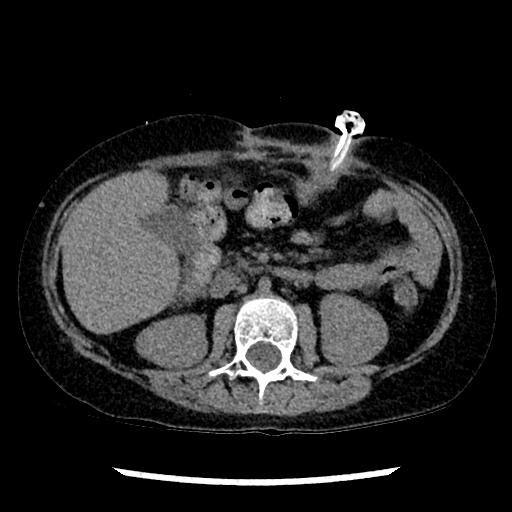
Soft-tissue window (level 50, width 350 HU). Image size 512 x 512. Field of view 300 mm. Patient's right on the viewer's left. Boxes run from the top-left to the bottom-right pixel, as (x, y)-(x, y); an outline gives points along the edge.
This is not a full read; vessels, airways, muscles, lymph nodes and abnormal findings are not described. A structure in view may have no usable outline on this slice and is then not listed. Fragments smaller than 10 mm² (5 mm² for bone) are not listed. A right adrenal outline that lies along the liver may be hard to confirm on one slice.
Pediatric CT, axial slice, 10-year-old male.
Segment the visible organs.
Vertebral canal: outline (258, 342) (267, 342) (273, 345) (279, 351) (280, 360) (277, 366) (270, 370) (263, 371) (256, 368) (248, 360) (246, 356) (248, 350) (251, 346)
Liver: outline (139, 170) (157, 172) (168, 182) (165, 200) (138, 214) (134, 220) (141, 232) (173, 251) (180, 270) (179, 285) (173, 298) (157, 312) (115, 331) (97, 333) (77, 319) (66, 297) (62, 269) (65, 229) (77, 207) (96, 189) (110, 180)
Gallbladder: outline (163, 206) (176, 207) (196, 228) (200, 240) (199, 245) (194, 251) (188, 253) (180, 252) (154, 235) (143, 231) (138, 226) (136, 218) (139, 215)
Stomach: outline (328, 158) (342, 160) (345, 163) (345, 169) (331, 189) (322, 190) (313, 202) (307, 206) (304, 206) (296, 194) (294, 183) (298, 180) (305, 181) (308, 178) (309, 167) (312, 161) (316, 159)
Pancreas: outline (229, 249) (238, 250) (251, 256) (262, 266) (260, 273) (253, 278) (240, 278) (234, 275) (224, 265) (224, 257)
Duodenum: outline (191, 255) (195, 256) (196, 258) (193, 274) (199, 282) (203, 284) (211, 283) (214, 280) (217, 273) (223, 269) (228, 270) (236, 278) (231, 288) (225, 295) (220, 297) (208, 295) (199, 296) (196, 294) (194, 288) (184, 281) (182, 274) (183, 264) (186, 258); outline (275, 267) (288, 267) (297, 270) (308, 271) (312, 274) (312, 277) (311, 280) (308, 282) (287, 279) (280, 277) (270, 271)
Small bowel: outline (298, 228) (302, 228) (308, 231) (322, 229) (325, 230) (325, 241) (322, 244) (295, 243) (290, 239) (290, 236) (292, 232); outline (378, 188) (400, 190) (407, 194) (437, 232) (443, 250) (433, 284) (424, 287) (411, 272) (387, 264) (380, 273) (381, 287) (371, 295) (358, 289) (322, 289) (313, 279) (321, 268) (343, 262) (367, 263) (385, 248) (408, 243) (412, 239) (408, 227) (395, 216) (387, 222) (380, 222) (360, 214) (335, 227) (324, 222) (342, 214)
Large bowel: outline (183, 284) (188, 285) (192, 288) (195, 300) (182, 307) (173, 309) (170, 305) (175, 298) (179, 288); outline (231, 169) (243, 174) (243, 184) (250, 195) (258, 183) (272, 182) (298, 200) (300, 212) (290, 225) (257, 229) (246, 222) (242, 210) (233, 210) (222, 203) (226, 226) (216, 242) (222, 257) (211, 279) (203, 282) (195, 274) (195, 253) (201, 243) (200, 232) (186, 216) (192, 203) (178, 197) (176, 186) (189, 172) (199, 179) (220, 179); outline (388, 266) (395, 266) (403, 270) (409, 276) (417, 288) (419, 296) (418, 304) (414, 312) (409, 316) (406, 316) (403, 313) (401, 307) (394, 301) (391, 288) (382, 278) (382, 272)
Right kidney: outline (184, 313) (197, 314) (206, 324) (207, 351) (202, 359) (192, 365) (172, 368) (157, 364) (139, 354) (135, 347) (135, 339) (144, 328) (165, 318)
Left kidney: outline (330, 293) (355, 297) (377, 311) (384, 319) (387, 339) (382, 349) (371, 359) (346, 365) (334, 363) (324, 356) (318, 308) (323, 297)
Bone: outline (259, 299) (279, 301) (293, 312) (296, 319) (296, 338) (289, 354) (289, 362) (296, 370) (315, 377) (314, 380) (295, 379) (288, 374) (282, 379) (269, 381) (261, 397) (258, 380) (252, 375) (239, 374) (231, 378) (224, 371) (210, 374) (233, 361) (237, 353) (235, 328) (238, 314) (245, 304) with a hole (258, 340) (275, 344) (282, 353) (279, 365) (265, 374) (254, 368) (245, 358) (248, 347)
Body surface (skin): outline (188, 113) (215, 114) (251, 126) (279, 122) (320, 124) (346, 138) (377, 134) (390, 136) (416, 146) (446, 171) (462, 192) (481, 229) (493, 267) (497, 295) (495, 324) (487, 353) (472, 379) (451, 402) (424, 415) (345, 431) (205, 433) (106, 415) (67, 394) (43, 370) (24, 337) (17, 293) (22, 244) (38, 204) (60, 173) (91, 147) (135, 126)